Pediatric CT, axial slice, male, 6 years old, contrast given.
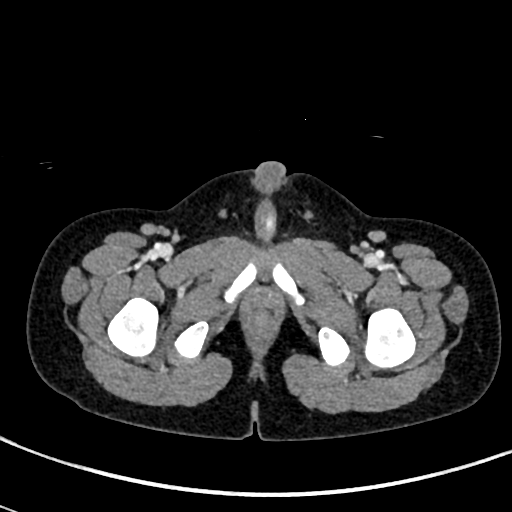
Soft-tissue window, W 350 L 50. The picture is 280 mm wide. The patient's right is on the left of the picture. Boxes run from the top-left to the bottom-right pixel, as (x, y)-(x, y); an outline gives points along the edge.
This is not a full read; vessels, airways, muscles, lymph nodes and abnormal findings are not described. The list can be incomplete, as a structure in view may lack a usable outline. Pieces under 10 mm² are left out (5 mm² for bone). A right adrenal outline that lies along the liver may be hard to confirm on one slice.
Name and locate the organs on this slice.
Right proximal femur: (108, 298)-(157, 356); 6.5 cm²
Left proximal femur: (365, 309)-(415, 366); 6.8 cm²
Other bones: (175, 321)-(208, 357); outline (249, 264) (252, 264) (256, 271) (253, 280) (238, 292) (230, 302) (227, 301) (225, 298) (226, 292) (231, 287) (234, 280); outline (278, 264) (281, 265) (293, 280) (297, 293) (303, 299) (303, 302) (301, 304) (298, 304) (296, 302) (296, 298) (293, 295) (282, 289) (276, 283) (273, 276) (273, 270); (318, 327)-(349, 365)
Skin surface: outline (266, 162) (314, 176) (370, 214) (412, 218) (443, 226) (477, 250) (493, 279) (501, 324) (497, 369) (477, 401) (446, 417) (369, 435) (317, 441) (222, 440) (163, 433) (94, 415) (52, 390) (41, 379) (27, 344) (28, 300) (39, 262) (48, 245) (64, 227) (78, 218) (107, 209) (165, 208) (212, 178)